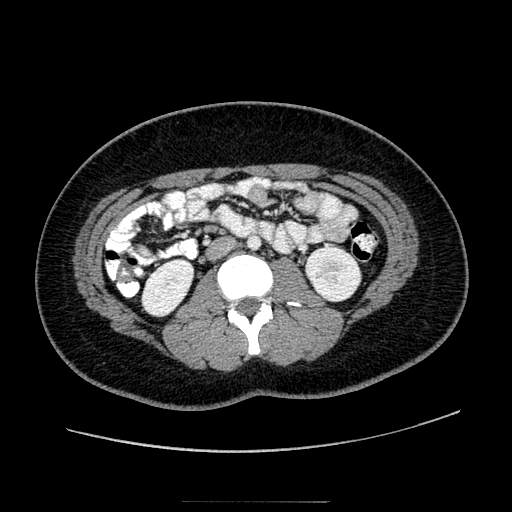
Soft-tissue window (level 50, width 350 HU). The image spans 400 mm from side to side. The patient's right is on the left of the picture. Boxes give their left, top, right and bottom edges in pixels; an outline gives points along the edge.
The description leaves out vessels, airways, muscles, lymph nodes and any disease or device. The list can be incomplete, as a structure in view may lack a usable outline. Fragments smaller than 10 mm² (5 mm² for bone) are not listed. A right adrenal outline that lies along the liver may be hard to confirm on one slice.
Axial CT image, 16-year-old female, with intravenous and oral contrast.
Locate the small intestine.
Outline (256, 176) (266, 176) (274, 181) (302, 181) (313, 190) (326, 192) (354, 205) (359, 215) (348, 225) (348, 234) (343, 242) (333, 245) (301, 243) (288, 253) (277, 252) (257, 234) (238, 237) (212, 221) (181, 222) (165, 229) (160, 219) (149, 212) (138, 219) (139, 232) (132, 242) (155, 253) (177, 242) (195, 238) (198, 249) (194, 259) (173, 255) (145, 265) (137, 257) (106, 245) (111, 231) (121, 219) (174, 189) (185, 191) (215, 182) (234, 184).
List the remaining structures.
Spinal canal: outline (244, 298) (253, 298) (257, 300) (259, 304) (258, 309) (250, 314) (244, 314) (240, 312) (237, 308) (237, 304) (240, 300)
Large intestine: outline (108, 249) (116, 250) (127, 256) (132, 256) (136, 258) (143, 266) (143, 273) (139, 280) (137, 291) (133, 296) (126, 296) (122, 294) (110, 277) (104, 261) (104, 253); outline (358, 219) (361, 219) (369, 224) (378, 237) (378, 243) (370, 259) (367, 261) (360, 261) (352, 254) (350, 250) (350, 228) (351, 225)
Right kidney: outline (175, 259) (183, 259) (191, 264) (193, 276) (190, 286) (184, 297) (171, 312) (162, 316) (152, 315) (142, 306) (141, 300) (145, 284) (150, 275) (158, 267)
Left kidney: outline (323, 247) (336, 247) (344, 250) (354, 259) (359, 268) (361, 278) (357, 288) (348, 298) (341, 301) (331, 301) (320, 295) (306, 273) (305, 268) (308, 257) (315, 250)
Skeleton: outline (241, 255) (253, 256) (262, 260) (271, 272) (272, 283) (261, 296) (245, 294) (232, 300) (229, 299) (223, 291) (217, 275) (225, 262); outline (263, 303) (270, 307) (272, 316) (261, 326) (258, 332) (258, 344) (260, 350) (259, 352) (256, 354) (250, 354) (248, 352) (248, 341) (246, 335) (232, 321) (229, 320) (228, 312) (231, 309) (233, 309) (238, 314) (244, 316) (251, 324) (255, 315) (260, 311) (260, 308); left=288, top=302, right=299, bottom=305
Outer skin contour: outline (239, 101) (297, 104) (349, 118) (391, 141) (422, 168) (449, 205) (465, 246) (469, 280) (465, 304) (455, 327) (439, 347) (411, 367) (362, 389) (332, 397) (291, 399) (270, 394) (257, 395) (214, 409) (181, 411) (135, 401) (86, 381) (63, 361) (53, 347) (36, 301) (38, 245) (54, 202) (84, 161) (122, 132) (169, 112)